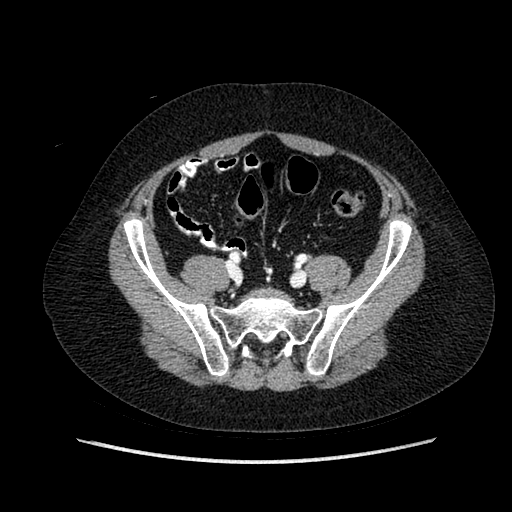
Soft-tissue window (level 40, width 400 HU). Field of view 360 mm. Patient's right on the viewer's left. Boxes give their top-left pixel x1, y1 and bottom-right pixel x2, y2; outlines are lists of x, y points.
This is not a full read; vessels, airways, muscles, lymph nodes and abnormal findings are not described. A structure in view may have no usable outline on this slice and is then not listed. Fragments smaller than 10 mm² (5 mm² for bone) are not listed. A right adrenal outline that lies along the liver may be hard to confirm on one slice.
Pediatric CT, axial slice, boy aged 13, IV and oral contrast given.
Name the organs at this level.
Small intestine and large intestine.
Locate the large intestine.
At x1=234 y1=171 x2=267 y2=223; x1=284 y1=154 x2=319 y2=195; x1=330 y1=186 x2=366 y2=217.
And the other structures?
- Small intestine: outline [196, 155, 206, 158, 207, 161, 201, 164, 194, 176, 188, 178, 183, 187, 177, 191, 177, 200, 181, 208, 189, 216, 202, 222, 209, 222, 212, 225, 217, 242, 222, 243, 233, 234, 244, 236, 246, 239, 245, 257, 235, 248, 220, 250, 205, 247, 194, 236, 181, 231, 166, 209, 165, 187, 168, 178, 183, 161]; x1=214 y1=156 x2=238 y2=173; x1=243 y1=151 x2=261 y2=169
- Skeleton: outline [133, 219, 140, 221, 142, 224, 149, 262, 164, 288, 173, 297, 184, 303, 202, 303, 205, 306, 209, 323, 218, 335, 222, 349, 227, 357, 227, 369, 224, 374, 214, 374, 208, 369, 191, 328, 183, 316, 147, 276, 134, 257, 124, 227, 127, 221]; outline [250, 298, 285, 300, 299, 311, 315, 308, 320, 311, 321, 317, 306, 341, 293, 344, 291, 352, 287, 356, 283, 350, 291, 338, 284, 330, 280, 330, 269, 341, 264, 341, 254, 332, 248, 331, 233, 347, 228, 342, 221, 323, 210, 312, 211, 306, 213, 304, 229, 310, 238, 307]; x1=242 y1=346 x2=248 y2=356; outline [395, 220, 405, 222, 411, 228, 403, 253, 346, 322, 336, 340, 325, 372, 320, 374, 311, 373, 308, 370, 306, 359, 316, 336, 323, 327, 328, 307, 355, 301, 375, 281, 385, 259, 390, 224]
- Outer skin contour: outline [228, 82, 307, 82, 344, 90, 384, 113, 423, 153, 478, 239, 493, 281, 495, 303, 487, 342, 477, 361, 458, 381, 408, 409, 358, 425, 295, 433, 242, 433, 193, 429, 153, 417, 107, 392, 70, 359, 54, 333, 42, 295, 44, 271, 54, 244, 107, 157, 136, 124, 162, 104, 186, 92]